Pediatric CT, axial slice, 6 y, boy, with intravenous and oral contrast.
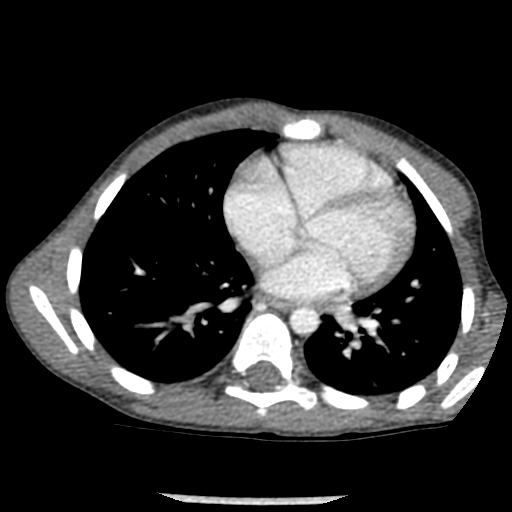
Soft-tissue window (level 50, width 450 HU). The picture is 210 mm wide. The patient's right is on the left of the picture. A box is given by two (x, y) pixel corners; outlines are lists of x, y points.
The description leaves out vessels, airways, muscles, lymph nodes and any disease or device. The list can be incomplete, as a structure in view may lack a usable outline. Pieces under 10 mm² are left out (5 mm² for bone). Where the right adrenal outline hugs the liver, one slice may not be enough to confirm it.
Structures:
- Right lung: outline (236, 129) (262, 130) (275, 136) (269, 145) (256, 149) (237, 165) (222, 202) (225, 225) (251, 272) (253, 282) (242, 296) (228, 297) (217, 306) (228, 312) (244, 300) (248, 310) (235, 342) (211, 368) (177, 381) (149, 379) (119, 363) (99, 341) (84, 315) (79, 290) (86, 244) (124, 184) (152, 159) (179, 143)
- Heart: outline (294, 141) (331, 141) (362, 150) (380, 161) (409, 197) (415, 227) (407, 259) (388, 282) (365, 296) (339, 302) (314, 302) (279, 293) (259, 277) (228, 228) (224, 198) (241, 164) (263, 148)
- Vertebral canal: (248, 362)-(279, 390)
- Esophagus: (268, 296)-(293, 310)
- Left lung: (305, 329)-(341, 375); outline (414, 196) (420, 197) (427, 205) (453, 254) (461, 289) (459, 319) (451, 343) (430, 371) (401, 384) (379, 383) (364, 367) (359, 354) (368, 339) (387, 350) (383, 337) (386, 328) (402, 322) (395, 316) (385, 317) (383, 309) (372, 297) (397, 277) (414, 253) (418, 233) with a hole (415, 277) (423, 285) (416, 297) (406, 304) (403, 297) (410, 292) (409, 282)
- Bone: outline (31, 286) (35, 286) (44, 293) (55, 315) (77, 348) (76, 353) (73, 353) (69, 350) (58, 333) (38, 310) (30, 293); (67, 248)-(81, 292); (70, 309)-(93, 349); (94, 174)-(125, 218); outline (114, 367) (121, 368) (146, 380) (151, 385) (153, 391) (151, 393) (142, 394) (131, 391) (124, 387) (113, 376) (112, 369); outline (266, 314) (278, 319) (287, 330) (291, 344) (290, 379) (299, 388) (315, 394) (316, 402) (308, 409) (294, 400) (282, 400) (266, 407) (262, 415) (255, 404) (226, 392) (229, 386) (237, 386) (252, 393) (276, 392) (279, 390) (278, 386) (285, 387) (288, 384) (280, 370) (269, 360) (260, 359) (249, 365) (243, 372) (237, 370) (234, 365) (234, 357) (244, 330) (256, 318); (284, 119)-(320, 139); outline (325, 387) (331, 388) (351, 396) (361, 398) (367, 404) (362, 408) (356, 409) (344, 409) (336, 407) (329, 403) (323, 397) (322, 395) (325, 391); outline (402, 158) (415, 170) (440, 203) (450, 222) (450, 232) (441, 223) (417, 186) (397, 166) (398, 162); (397, 385)-(425, 408); (437, 353)-(457, 384); outline (479, 367) (482, 368) (482, 373) (476, 381) (476, 383) (452, 405) (448, 407) (443, 407) (441, 404) (455, 386) (470, 372); (462, 288)-(474, 332)
- Body surface (skin): outline (227, 98) (259, 98) (299, 108) (347, 110) (380, 118) (436, 149) (468, 180) (479, 205) (487, 258) (504, 294) (506, 310) (481, 376) (461, 407) (446, 422) (423, 430) (349, 435) (319, 441) (268, 435) (197, 433) (147, 423) (116, 411) (50, 371) (21, 339) (2, 301) (4, 286) (19, 262) (141, 135) (179, 112)